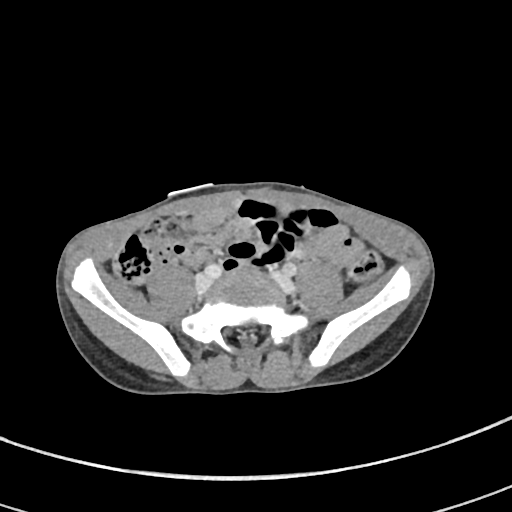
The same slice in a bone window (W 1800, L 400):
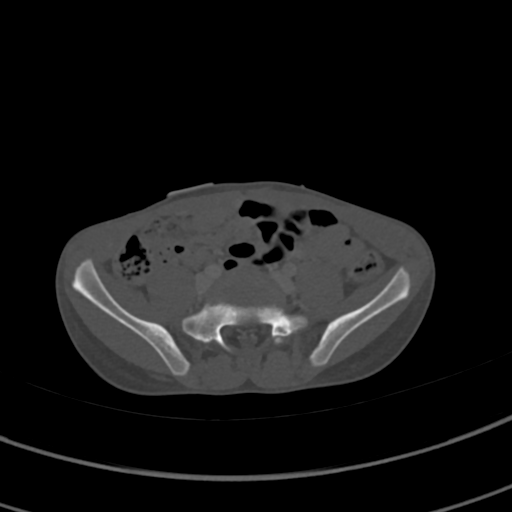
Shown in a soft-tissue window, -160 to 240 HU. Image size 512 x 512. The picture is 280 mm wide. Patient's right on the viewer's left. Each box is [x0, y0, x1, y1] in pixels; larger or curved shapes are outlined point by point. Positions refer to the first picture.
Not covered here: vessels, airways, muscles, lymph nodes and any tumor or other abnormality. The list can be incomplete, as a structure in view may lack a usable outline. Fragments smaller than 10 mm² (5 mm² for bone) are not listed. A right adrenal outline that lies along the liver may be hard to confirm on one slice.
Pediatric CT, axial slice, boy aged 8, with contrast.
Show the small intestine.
Outline 239,197 280,205 329,208 366,246 344,270 327,259 287,260 271,269 243,268 234,271 224,271 216,262 209,262 198,269 171,264 156,266 154,249 141,233 155,216 184,216.
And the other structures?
Large intestine: [111, 232, 154, 287]; [346, 248, 384, 283]
Skeleton: outline 86,259 91,260 107,291 125,310 139,318 155,322 166,329 189,364 185,374 174,374 149,343 100,309 72,286 77,267; outline 219,302 245,308 275,306 287,315 303,317 306,323 279,342 274,340 272,329 267,323 262,323 253,318 235,325 225,325 220,329 224,347 214,340 200,341 184,331 182,322 185,318 197,313 207,304 213,305; outline 401,267 409,275 409,292 407,296 350,332 324,364 312,364 310,355 319,343 328,324 335,318 371,300 384,288
Outer skin contour: outline 223,182 281,182 301,186 398,220 423,239 433,261 431,296 415,332 390,362 370,375 336,385 280,393 229,392 219,395 202,392 171,395 135,393 113,385 86,362 68,334 56,295 56,274 66,245 91,226 150,206 173,192 200,184